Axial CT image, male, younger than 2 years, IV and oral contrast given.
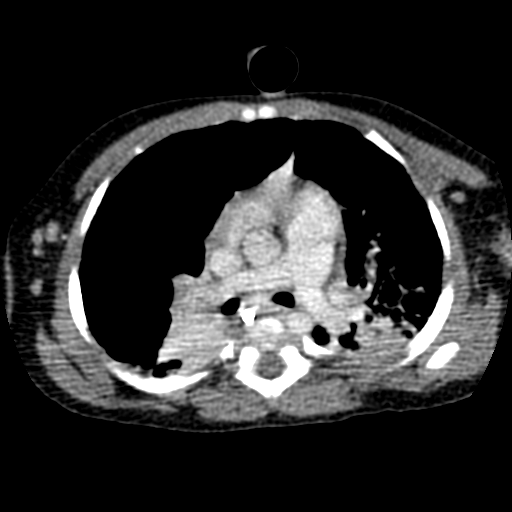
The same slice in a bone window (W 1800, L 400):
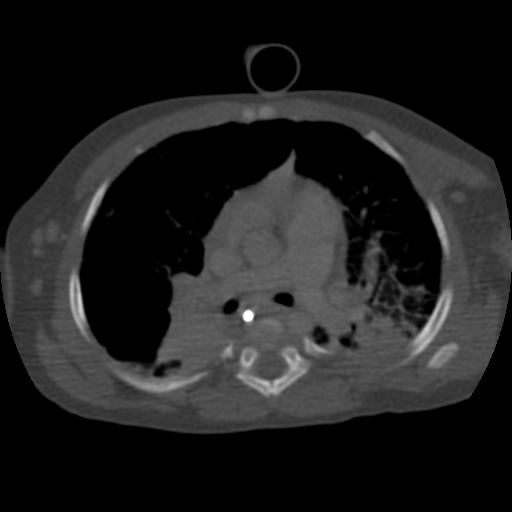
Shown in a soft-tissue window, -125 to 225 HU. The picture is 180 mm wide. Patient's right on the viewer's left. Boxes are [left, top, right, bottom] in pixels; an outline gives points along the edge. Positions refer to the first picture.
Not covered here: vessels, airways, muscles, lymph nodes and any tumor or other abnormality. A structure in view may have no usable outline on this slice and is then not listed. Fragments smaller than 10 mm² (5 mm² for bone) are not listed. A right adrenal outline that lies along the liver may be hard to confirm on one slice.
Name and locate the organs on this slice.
Spinal canal: [258, 350, 283, 375]
Right lung: outline 272,119 281,121 281,163 259,181 236,189 223,204 202,239 201,270 195,275 180,272 169,279 171,299 167,309 170,319 153,363 147,366 116,358 90,327 80,283 84,242 108,188 136,157 170,136 226,122 250,123
Left lung: outline 284,119 335,122 352,128 401,166 423,201 441,250 439,291 430,312 423,313 417,306 425,291 421,285 407,286 397,279 392,267 381,267 382,248 378,233 366,242 360,270 351,274 347,268 349,240 345,214 348,208 329,189 296,172 296,155 292,151 287,157 282,156
Heart: outline 305,185 327,193 341,214 344,247 341,262 333,276 317,286 275,288 238,285 218,276 210,263 210,246 216,231 229,216 245,204 279,208
Thymus: outline 287,162 290,163 291,175 294,182 293,193 287,200 279,205 274,206 250,200 242,201 220,221 229,204 237,195 258,187
Esophagus: [236, 304, 262, 327]
Bones: [68, 269, 89, 340]; outline 106,180 107,185 99,203 86,229 82,233 81,224 91,199 97,189; outline 115,369 121,372 127,372 131,375 135,375 142,379 163,379 173,375 189,377 197,373 206,373 199,379 183,387 168,392 157,393 141,389 129,383 120,377 114,370; [220, 340, 233, 358]; outline 287,345 295,347 298,353 310,364 307,371 302,376 286,387 278,395 266,397 236,377 236,374 240,369 238,363 241,351 243,348 250,346 254,347 259,354 253,364 253,373 260,378 270,381 278,378 287,368 287,364 280,355 281,349; [242, 109, 255, 119]; [252, 318, 282, 335]; [259, 108, 271, 117]; [302, 336, 332, 355]; outline 372,131 388,143 401,157 403,161 402,162 368,138 367,135; outline 448,285 452,290 452,301 447,317 440,330 422,352 406,362 402,363 409,356 410,342 427,323 436,307 436,304 443,290; [427, 342, 458, 368]; [429, 200, 449, 257]
Skin surface: outline 259,90 338,91 380,98 436,124 492,161 507,211 511,270 499,333 472,391 459,401 428,409 384,411 330,423 211,433 118,423 85,417 65,409 36,386 10,326 0,257 13,218 67,154 110,119 164,100 251,94